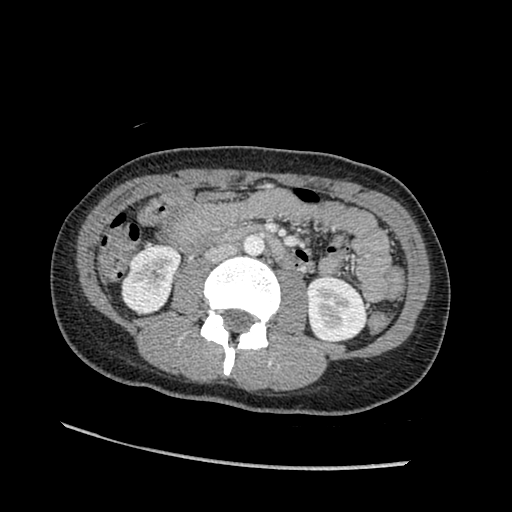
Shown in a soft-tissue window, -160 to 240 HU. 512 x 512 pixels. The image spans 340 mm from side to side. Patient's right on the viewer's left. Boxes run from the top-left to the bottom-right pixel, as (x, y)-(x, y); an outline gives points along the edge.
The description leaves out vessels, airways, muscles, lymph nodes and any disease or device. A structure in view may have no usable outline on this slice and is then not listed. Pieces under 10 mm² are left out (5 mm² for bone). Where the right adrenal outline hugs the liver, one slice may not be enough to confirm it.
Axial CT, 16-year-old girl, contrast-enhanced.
Outlined structures:
- Duodenum: outline (256, 224) (264, 225) (286, 247) (291, 255) (287, 261) (279, 263) (275, 259) (272, 250) (266, 240) (258, 232) (255, 231) (235, 241) (219, 243) (216, 239) (217, 236) (224, 232)
- Small intestine: outline (294, 187) (311, 189) (324, 201) (348, 204) (376, 217) (377, 226) (388, 238) (391, 257) (391, 265) (385, 271) (383, 301) (373, 302) (363, 295) (362, 283) (354, 274) (356, 256) (353, 251) (345, 255) (337, 276) (319, 276) (314, 272) (282, 266) (292, 259) (297, 247) (308, 247) (317, 263) (334, 234) (347, 240) (355, 237) (343, 229) (258, 218) (223, 229) (212, 237) (207, 246) (187, 257) (174, 245) (156, 237) (155, 231) (162, 222) (203, 192) (252, 192)
- Large intestine: (96, 210)-(142, 284); outline (175, 190) (191, 190) (194, 196) (189, 202) (171, 212) (155, 225) (145, 226) (138, 221) (138, 214) (146, 202) (160, 194); (368, 311)-(395, 335); (387, 265)-(405, 301)
- Right kidney: outline (157, 245) (174, 248) (181, 259) (172, 274) (170, 290) (163, 304) (149, 313) (140, 313) (124, 302) (121, 293) (122, 282) (130, 271) (132, 259) (145, 248)
- Left kidney: outline (319, 278) (340, 279) (351, 286) (361, 298) (365, 322) (353, 337) (345, 340) (328, 341) (314, 333) (309, 319) (308, 285)
- Bones: outline (240, 257) (256, 260) (273, 273) (279, 285) (280, 300) (277, 309) (264, 324) (267, 345) (257, 349) (242, 349) (238, 344) (239, 337) (248, 332) (253, 324) (261, 321) (258, 317) (237, 307) (212, 311) (221, 316) (222, 325) (228, 333) (228, 346) (235, 352) (234, 363) (226, 375) (223, 372) (223, 346) (201, 334) (211, 309) (204, 295) (204, 284) (210, 273) (223, 262)
- Skin surface: outline (192, 146) (260, 146) (325, 152) (383, 170) (410, 191) (439, 241) (450, 290) (447, 322) (439, 350) (427, 372) (413, 387) (386, 403) (348, 415) (258, 413) (211, 401) (180, 399) (145, 387) (119, 383) (94, 370) (72, 350) (58, 326) (50, 290) (52, 253) (64, 220) (95, 185) (123, 164) (152, 152)